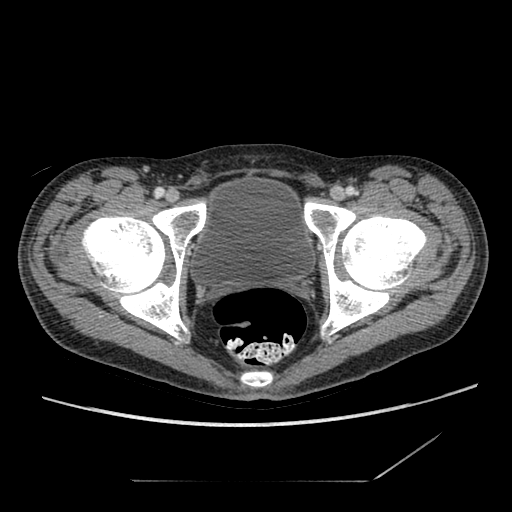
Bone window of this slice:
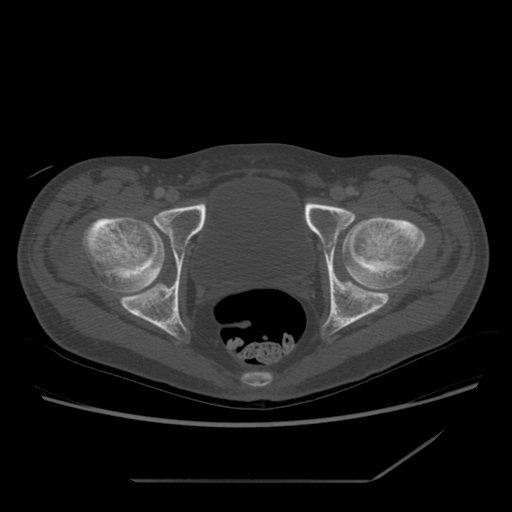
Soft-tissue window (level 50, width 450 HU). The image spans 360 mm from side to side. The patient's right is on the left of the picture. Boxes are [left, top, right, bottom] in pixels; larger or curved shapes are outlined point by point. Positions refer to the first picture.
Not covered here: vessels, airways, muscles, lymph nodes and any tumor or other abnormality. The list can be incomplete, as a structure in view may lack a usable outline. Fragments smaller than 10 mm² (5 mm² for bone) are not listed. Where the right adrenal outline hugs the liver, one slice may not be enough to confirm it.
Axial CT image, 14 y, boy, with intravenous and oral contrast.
Structures:
- Right proximal femur: outline 101,217 134,218 155,230 163,243 164,261 153,282 126,293 113,291 100,283 84,249 82,235 92,221
- Urinary bladder: outline 244,178 275,180 287,185 295,194 314,255 313,267 305,276 280,282 237,285 210,285 193,279 191,258 207,221 213,189
- Rectum: outline 255,286 285,289 303,303 309,318 305,336 298,347 281,362 264,370 245,368 232,356 216,332 210,311 212,302 219,296
- Left proximal femur: outline 376,216 409,221 426,234 425,242 415,255 409,275 400,283 384,289 371,288 356,281 346,270 342,258 342,244 349,231 361,220
- Other bones: outline 200,202 205,204 206,218 203,227 188,240 185,246 178,291 179,317 187,331 182,339 175,339 161,328 130,313 122,306 120,298 127,293 145,291 159,282 168,287 172,285 176,278 176,264 170,239 154,224 152,218 164,210; [241, 372, 271, 386]; outline 309,201 334,205 355,214 355,219 338,234 335,243 333,266 337,278 342,282 349,280 362,288 365,286 386,292 389,296 387,302 376,311 333,333 328,331 331,328 329,326 322,334 322,326 330,311 329,281 324,248 319,245 319,237 305,222 304,206; [338, 258, 343, 266]
- Outer skin contour: outline 230,144 284,144 336,158 412,156 428,160 451,173 477,206 488,251 481,291 461,328 444,343 377,373 332,389 279,402 240,402 207,397 90,361 62,348 38,320 18,269 22,228 42,189 59,173 86,160 114,156 175,158